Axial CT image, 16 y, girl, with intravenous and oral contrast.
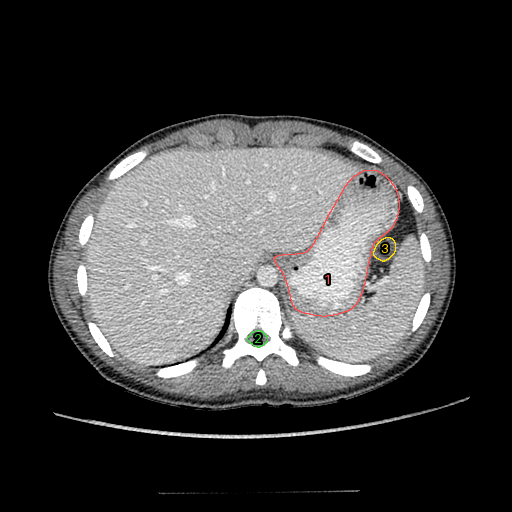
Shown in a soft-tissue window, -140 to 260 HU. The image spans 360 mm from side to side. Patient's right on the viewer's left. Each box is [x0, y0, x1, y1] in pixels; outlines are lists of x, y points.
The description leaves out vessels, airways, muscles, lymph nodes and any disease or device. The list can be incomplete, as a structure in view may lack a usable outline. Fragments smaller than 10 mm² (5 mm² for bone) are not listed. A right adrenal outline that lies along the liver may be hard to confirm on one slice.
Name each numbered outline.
1: stomach
2: spinal canal
3: large intestine
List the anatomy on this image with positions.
[{"structure": "spinal canal", "location": ["outline 256,330 262,331 267,336 267,341 259,347 253,345 247,340 247,337 251,332"]},
{"structure": "liver", "location": ["outline 260,147 316,150 349,161 361,169 345,180 305,247 296,250 265,249 261,253 252,271 229,295 220,328 210,343 188,357 163,364 142,364 125,358 96,323 90,305 86,253 96,216 108,191 138,166 162,154"]},
{"structure": "spleen", "location": ["outline 409,235 413,235 419,244 423,284 402,340 389,351 365,362 334,359 308,345 292,325 290,313 333,318 367,304 381,288 396,254"]},
{"structure": "stomach", "location": ["outline 363,170 377,170 394,185 399,200 397,218 373,244 363,290 351,309 326,316 301,312 292,305 285,278 273,258 305,252 314,242 344,186"]},
{"structure": "large intestine", "location": ["outline 385,237 390,237 394,240 395,251 388,259 382,261 373,255 373,251 376,244"]},
{"structure": "skeleton", "location": ["outline 81,265 85,267 88,282 88,286 84,294 81,294 79,292 77,286 77,269", "outline 90,215 94,220 92,230 88,240 82,244 79,241 79,230 84,220", "outline 90,323 93,323 97,326 108,342 113,355 108,355 95,341 89,330", "outline 138,152 143,152 145,154 139,163 130,168 122,175 116,178 110,178 111,172 122,160", "outline 188,361 192,361 194,363 194,366 191,371 182,376 164,378 158,375 158,372 163,368 174,366", "outline 254,287 260,288 277,299 281,316 278,336 294,350 298,360 297,365 289,364 276,353 268,354 261,360 246,354 236,358 229,367 223,365 224,351 231,349 238,341 238,333 233,320 236,300 242,292 with a hole 256,325 259,325 270,337 270,340 261,347 255,347 244,340", "[255, 369, 266, 385]", "[282, 328, 290, 338]", "outline 322,358 355,365 366,365 369,368 369,370 364,374 357,376 343,376 330,371 319,363 319,361", "outline 354,142 366,145 380,157 380,160 375,163 363,158 352,151 352,146", "outline 409,186 414,187 422,197 423,208 420,212 413,206 408,196 407,190", "outline 425,294 429,294 429,305 422,322 413,330 413,318 418,304", "outline 423,233 427,237 427,240 430,245 431,257 429,261 426,261 424,259 421,251 420,236"]},
{"structure": "outer skin contour", "location": ["outline 215,114 301,116 346,126 390,151 430,188 451,233 455,279 449,305 433,341 406,373 366,393 323,405 196,409 152,401 111,383 74,344 54,309 48,285 50,253 69,206 101,169 138,140 167,126"]}]